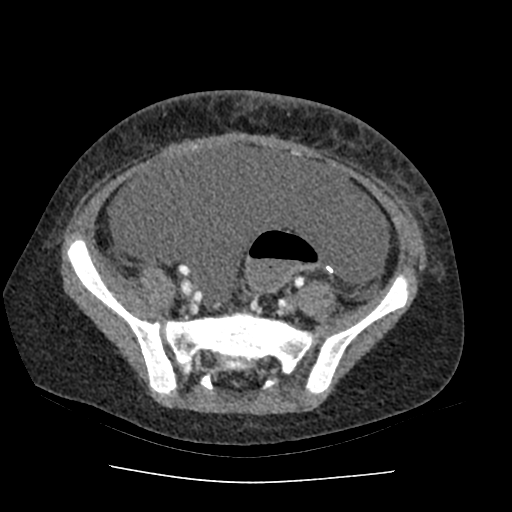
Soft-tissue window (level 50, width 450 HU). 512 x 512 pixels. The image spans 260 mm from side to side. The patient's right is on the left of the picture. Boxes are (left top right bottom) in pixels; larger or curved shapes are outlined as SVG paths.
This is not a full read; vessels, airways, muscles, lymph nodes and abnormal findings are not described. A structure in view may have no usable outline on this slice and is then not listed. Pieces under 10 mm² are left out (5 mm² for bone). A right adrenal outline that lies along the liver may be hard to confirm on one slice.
Axial CT, boy aged 4, with intravenous contrast.
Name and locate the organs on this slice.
The large bowel is at outline M267 228H280L307 238L319 252L321 257L319 268L294 273L273 293L251 289L244 273L246 251L251 239Z. Bone at outline M76 240H81L85 244L100 279L116 301L134 317L151 324L156 322L159 324L162 348L171 365L175 380V387L168 393L156 391L150 385V377L140 344L128 322L93 294L78 277L67 252Z; outline M236 314L279 321L307 333L311 336V343L288 373L283 370L281 360L272 354L248 359L202 347L190 356L189 369L186 371V365L178 361L166 337V324L231 317Z; (201 375 211 389); (229 362 239 366); (265 380 273 386); outline M400 276L406 282L407 298L404 305L375 319L363 328L344 348L328 386L323 391L312 392L307 387L308 379L326 340L354 326L369 315L380 304L396 279Z. Body surface (skin) at outline M209 90L271 92L339 109L388 139L426 180L447 223L463 307V343L459 361L448 382L430 400L381 421L311 439L259 446L204 445L157 435L93 407L63 399L46 391L33 379L16 343L3 302V291L60 182L79 157L124 118L167 98Z.